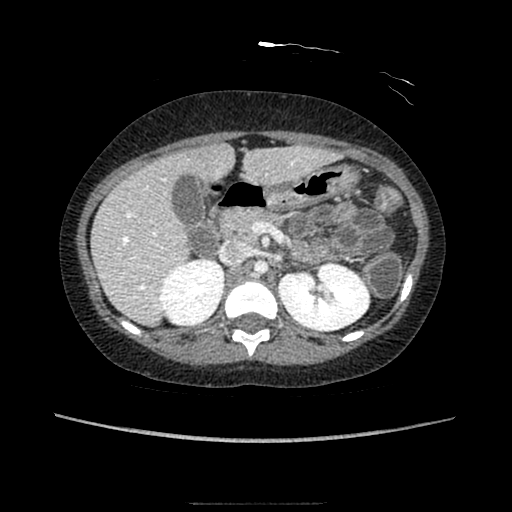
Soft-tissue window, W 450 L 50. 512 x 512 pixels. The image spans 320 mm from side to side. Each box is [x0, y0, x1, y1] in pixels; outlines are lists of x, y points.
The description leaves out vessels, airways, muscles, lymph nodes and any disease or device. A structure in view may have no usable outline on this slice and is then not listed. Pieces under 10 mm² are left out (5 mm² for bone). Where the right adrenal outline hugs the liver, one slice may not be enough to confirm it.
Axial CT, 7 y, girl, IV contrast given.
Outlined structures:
[{"structure": "liver", "location": ["outline 213,143 229,144 234,152 234,164 228,172 208,184 191,171 177,173 170,181 166,202 171,216 183,229 188,256 170,266 157,283 155,295 160,322 154,326 138,323 112,303 100,282 91,253 91,231 98,209 119,182 140,168 171,154", "outline 286,146 315,148 341,154 343,157 304,175 276,184 257,184 242,175 241,166 245,151"]},
{"structure": "right kidney", "location": ["outline 199,259 211,260 221,267 223,271 221,296 209,317 194,325 178,325 166,317 160,303 160,289 166,275 171,270 186,262"]},
{"structure": "gallbladder", "location": ["outline 184,173 193,174 201,187 205,221 218,242 217,252 212,257 201,257 193,251 185,228 177,221 170,207 169,192 172,182 177,176"]},
{"structure": "duodenum", "location": ["outline 236,181 244,181 262,186 265,190 267,206 264,208 233,206 226,209 220,216 221,232 217,234 213,231 207,221 208,212 225,190"]},
{"structure": "large intestine", "location": ["[208, 180, 225, 195]", "[363, 252, 402, 299]", "[375, 184, 403, 214]"]},
{"structure": "pancreas", "location": ["outline 233,209 256,209 266,211 278,216 279,222 277,224 274,224 270,221 260,219 253,222 251,224 251,229 257,235 257,241 255,244 240,239 230,238 227,237 224,233 222,221 225,214"]},
{"structure": "spinal canal", "location": ["[236, 314, 264, 332]"]},
{"structure": "stomach", "location": ["outline 339,164 349,165 357,172 358,182 353,188 301,207 279,209 271,204 268,196 270,187 293,182 324,168"]},
{"structure": "left kidney", "location": ["outline 328,263 341,265 355,273 367,289 369,303 365,312 349,325 323,331 309,329 295,320 284,307 279,294 279,283 285,275 295,272 304,272 316,278 318,269"]},
{"structure": "small intestine", "location": ["outline 340,202 349,202 357,207 376,211 393,232 391,244 384,250 346,259 318,264 296,261 291,254 288,236 290,218 319,205"]},
{"structure": "bones", "location": ["[121, 321, 139, 334]", "[225, 281, 277, 318]", "outline 238,329 252,335 260,330 266,329 268,331 269,338 260,341 255,347 252,354 250,355 248,353 247,348 240,341 235,341 232,338 234,332", "[342, 331, 363, 341]", "[400, 275, 411, 300]"]},
{"structure": "skin surface", "location": ["outline 216,90 287,92 314,96 344,106 390,136 427,181 437,202 445,234 441,281 433,304 415,336 395,358 379,369 330,385 295,389 173,385 145,378 116,365 94,345 78,323 66,297 59,257 62,220 78,183 106,146 137,118 172,100"]}]